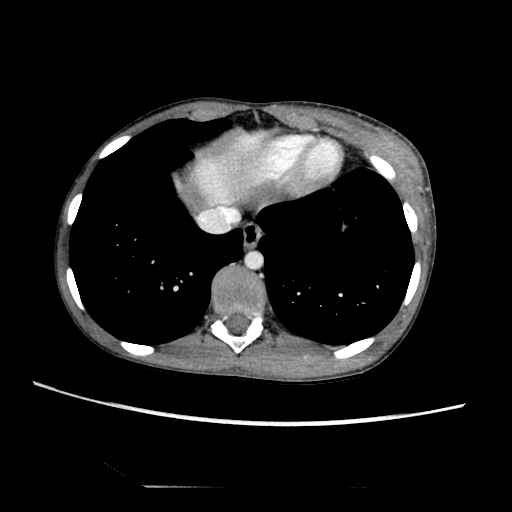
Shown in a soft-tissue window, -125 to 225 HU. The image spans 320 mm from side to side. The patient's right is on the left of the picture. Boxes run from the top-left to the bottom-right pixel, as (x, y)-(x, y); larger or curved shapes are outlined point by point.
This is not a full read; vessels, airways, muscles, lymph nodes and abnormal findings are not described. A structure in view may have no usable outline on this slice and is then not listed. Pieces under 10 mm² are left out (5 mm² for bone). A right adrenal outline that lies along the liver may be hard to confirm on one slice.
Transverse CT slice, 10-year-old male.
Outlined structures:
Right lung: outline (221, 118) (229, 122) (222, 131) (178, 146) (189, 156) (171, 167) (167, 177) (173, 195) (202, 232) (220, 236) (240, 230) (241, 256) (213, 274) (207, 306) (190, 331) (150, 345) (121, 339) (105, 329) (86, 308) (70, 262) (70, 236) (88, 181) (102, 160) (157, 124) (169, 120) (210, 122)
Liver: outline (260, 131) (268, 131) (270, 135) (258, 160) (256, 174) (258, 179) (269, 188) (230, 204) (208, 204) (202, 201) (196, 195) (191, 182) (192, 169) (196, 162) (232, 140)
Vertebral canal: (226, 310)-(251, 331)
Esophagus: (243, 222)-(260, 249)
Left lung: outline (359, 168) (378, 174) (397, 195) (409, 231) (413, 266) (397, 310) (378, 331) (348, 343) (324, 343) (290, 330) (276, 314) (266, 287) (264, 254) (258, 246) (260, 239) (267, 234) (258, 217) (264, 209) (274, 205) (295, 202) (321, 191) (334, 192) (335, 184) (341, 178) with a hole (339, 207) (347, 221) (353, 213) (358, 216) (356, 223) (344, 234) (338, 231) (341, 222)
Heart: outline (285, 132) (320, 134) (331, 137) (340, 144) (343, 149) (343, 160) (337, 174) (327, 186) (312, 192) (287, 193) (260, 177) (260, 162) (266, 147) (277, 135)
Bone: (66, 269)-(82, 307); (67, 195)-(81, 223); (100, 136)-(128, 157); (122, 342)-(153, 355); outline (257, 317) (261, 319) (262, 326) (259, 335) (238, 352) (236, 352) (229, 344) (216, 336) (212, 331) (212, 324) (219, 320) (230, 336) (241, 337) (247, 333) (247, 329) (253, 320); outline (369, 338) (373, 340) (372, 342) (360, 352) (346, 358) (336, 357) (335, 352) (338, 350) (355, 342); outline (371, 156) (377, 156) (387, 162) (394, 171) (393, 177) (387, 178) (383, 175) (373, 164) (370, 159); (404, 203)-(417, 231); outline (417, 263) (420, 267) (420, 276) (418, 284) (409, 302) (405, 303) (408, 285) (410, 282) (414, 266)
Body surface (skin): outline (198, 97) (244, 102) (303, 100) (349, 108) (395, 129) (421, 155) (427, 168) (435, 211) (436, 241) (431, 274) (411, 327) (393, 351) (372, 369) (350, 379) (307, 385) (167, 373) (111, 356) (92, 342) (71, 317) (60, 295) (55, 272) (56, 230) (68, 192) (103, 145) (117, 132) (162, 106)